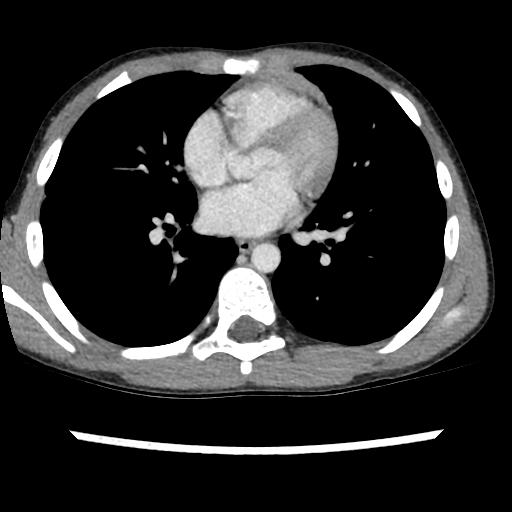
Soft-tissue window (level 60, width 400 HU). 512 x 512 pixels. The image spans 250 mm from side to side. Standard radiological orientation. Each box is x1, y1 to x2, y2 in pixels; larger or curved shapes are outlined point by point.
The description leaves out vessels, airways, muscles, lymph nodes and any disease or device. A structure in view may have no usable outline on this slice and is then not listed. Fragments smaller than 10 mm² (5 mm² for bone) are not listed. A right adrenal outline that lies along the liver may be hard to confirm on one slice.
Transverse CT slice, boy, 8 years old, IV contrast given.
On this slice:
- Right lung: outline [174, 72, 226, 75, 234, 79, 191, 122, 181, 144, 181, 159, 176, 162, 167, 157, 163, 161, 177, 175, 184, 176, 185, 183, 195, 191, 196, 207, 191, 220, 182, 226, 171, 211, 162, 216, 152, 215, 149, 220, 153, 226, 147, 232, 147, 239, 152, 246, 164, 242, 169, 248, 171, 273, 168, 288, 178, 276, 178, 266, 191, 258, 189, 252, 183, 255, 176, 247, 178, 236, 185, 228, 198, 236, 219, 240, 230, 238, 237, 254, 221, 274, 205, 314, 188, 333, 158, 345, 125, 345, 87, 327, 68, 308, 54, 286, 44, 260, 44, 232, 40, 220, 42, 205, 48, 197, 46, 185, 62, 147, 86, 111, 105, 96, 129, 84] with a hole [156, 118, 168, 135, 166, 148, 161, 144, 161, 130] with a hole [140, 141, 150, 156, 148, 158, 132, 149] with a hole [139, 162, 150, 169, 149, 175, 139, 171, 131, 174, 103, 170, 113, 165, 129, 166]
- Heart: outline [253, 82, 266, 82, 291, 90, 331, 117, 337, 133, 337, 153, 331, 173, 305, 218, 291, 230, 259, 237, 199, 233, 193, 228, 199, 200, 196, 186, 185, 166, 186, 137, 209, 108]
- Spinal canal: x1=234 y1=315 x2=257 y2=341
- Esophagus: x1=238 y1=240 x2=251 y2=254
- Thymus: outline [259, 72, 287, 73, 303, 78, 314, 85, 319, 90, 327, 105, 327, 109, 313, 99, 295, 89, 272, 81, 257, 79, 252, 75]
- Left lung: outline [306, 66, 333, 66, 353, 72, 382, 88, 397, 103, 421, 133, 429, 149, 437, 187, 445, 206, 443, 264, 433, 290, 401, 328, 367, 343, 343, 343, 305, 333, 284, 314, 272, 289, 272, 279, 282, 263, 280, 241, 283, 237, 304, 248, 312, 243, 321, 245, 323, 249, 319, 250, 317, 261, 326, 268, 332, 262, 332, 249, 348, 237, 350, 230, 363, 217, 332, 229, 319, 227, 318, 221, 310, 229, 304, 226, 330, 185, 340, 155, 340, 130, 334, 107, 319, 85, 300, 70] with a hole [349, 209, 354, 214, 343, 220, 341, 215]
- Skeleton: outline [3, 285, 9, 286, 24, 301, 29, 304, 62, 338, 74, 347, 74, 350, 69, 351, 59, 344, 28, 312, 16, 305, 7, 302, 3, 296]; x1=25 y1=222 x2=42 y2=266; outline [57, 139, 61, 141, 61, 144, 55, 164, 44, 183, 39, 184, 37, 181, 37, 170, 40, 162, 49, 147]; outline [44, 283, 49, 284, 53, 288, 76, 321, 78, 331, 83, 336, 85, 341, 76, 337, 57, 318, 51, 310, 43, 292, 42, 285]; x1=98 y1=72 x2=130 y2=97; outline [187, 336, 192, 337, 187, 347, 184, 351, 179, 352, 175, 355, 148, 359, 131, 359, 122, 355, 122, 352, 129, 348, 161, 346, 176, 342]; outline [236, 268, 248, 268, 264, 281, 272, 303, 274, 319, 271, 323, 265, 324, 248, 314, 243, 314, 230, 324, 226, 332, 227, 337, 237, 343, 260, 342, 271, 336, 284, 341, 282, 347, 251, 359, 249, 361, 251, 370, 248, 373, 241, 371, 240, 365, 243, 361, 241, 359, 226, 352, 214, 352, 201, 360, 192, 351, 195, 345, 215, 331, 220, 318, 218, 314, 220, 285, 226, 274]; x1=224 y1=59 x2=258 y2=73; outline [440, 288, 443, 289, 440, 302, 431, 317, 425, 324, 412, 337, 397, 349, 390, 352, 381, 353, 379, 351, 385, 347, 421, 311, 434, 293]; x1=392 y1=91 x2=420 y2=125; x1=437 y1=161 x2=452 y2=197; x1=444 y1=216 x2=459 y2=258
- Outer skin contour: outline [292, 42, 321, 42, 363, 52, 410, 82, 436, 113, 465, 169, 489, 240, 494, 297, 491, 311, 480, 330, 451, 355, 426, 369, 404, 377, 319, 395, 257, 392, 202, 398, 147, 396, 60, 374, 26, 355, 16, 342, 1, 304, 1, 211, 16, 184, 38, 129, 58, 99, 102, 64, 139, 49, 159, 46, 243, 49]